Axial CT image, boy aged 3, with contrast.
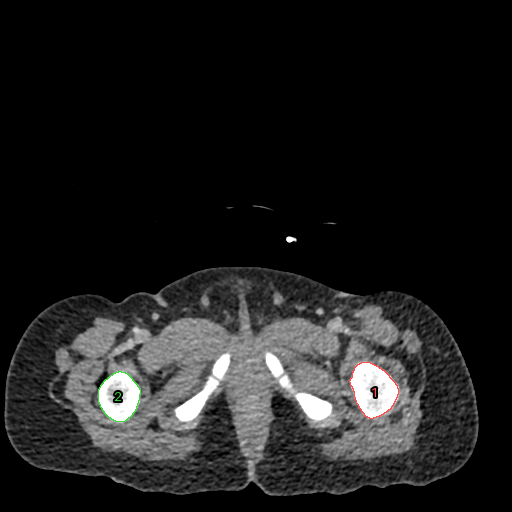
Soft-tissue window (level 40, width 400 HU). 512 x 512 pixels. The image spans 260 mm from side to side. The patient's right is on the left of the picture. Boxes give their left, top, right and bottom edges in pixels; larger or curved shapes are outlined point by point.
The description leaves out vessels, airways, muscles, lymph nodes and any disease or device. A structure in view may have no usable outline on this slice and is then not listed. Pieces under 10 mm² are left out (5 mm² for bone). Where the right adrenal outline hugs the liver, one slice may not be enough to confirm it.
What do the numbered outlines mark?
1: left proximal femur
2: right proximal femur
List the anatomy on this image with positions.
| Label | Position |
|---|---|
| Right proximal femur | outline (118, 371) (127, 373) (140, 389) (136, 409) (125, 421) (115, 421) (108, 417) (98, 402) (98, 389) (100, 385) (110, 375) |
| Left proximal femur | outline (361, 362) (370, 362) (384, 370) (398, 388) (397, 397) (391, 408) (383, 414) (373, 418) (365, 416) (361, 411) (356, 403) (354, 392) (349, 382) (354, 367) |
| Other bones | outline (211, 377) (217, 380) (218, 382) (207, 396) (196, 416) (190, 420) (181, 420) (176, 415) (176, 409) (202, 391); left=213, top=354, right=229, bottom=378; left=266, top=353, right=283, bottom=376; left=280, top=376, right=290, bottom=387; outline (299, 393) (306, 393) (329, 403) (331, 406) (330, 413) (326, 417) (319, 420) (311, 418) (304, 411) (296, 397) (296, 395) |
| Skin surface | outline (231, 266) (282, 270) (358, 294) (402, 292) (428, 305) (453, 336) (475, 393) (477, 436) (466, 462) (453, 473) (424, 485) (390, 485) (345, 493) (299, 495) (275, 495) (254, 488) (163, 493) (136, 489) (102, 477) (44, 469) (28, 462) (16, 451) (1, 422) (2, 389) (20, 338) (42, 311) (73, 296) (124, 298) (156, 290) (200, 270) |